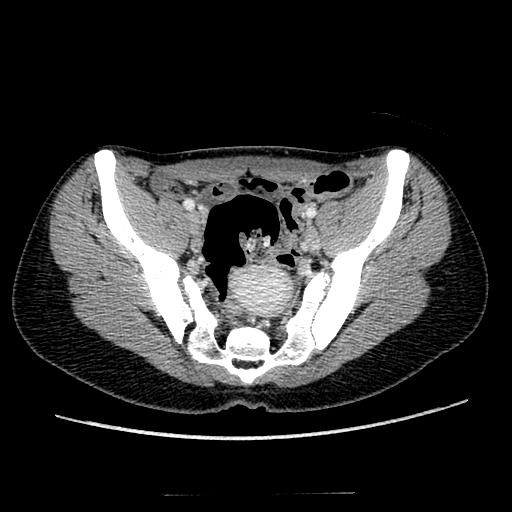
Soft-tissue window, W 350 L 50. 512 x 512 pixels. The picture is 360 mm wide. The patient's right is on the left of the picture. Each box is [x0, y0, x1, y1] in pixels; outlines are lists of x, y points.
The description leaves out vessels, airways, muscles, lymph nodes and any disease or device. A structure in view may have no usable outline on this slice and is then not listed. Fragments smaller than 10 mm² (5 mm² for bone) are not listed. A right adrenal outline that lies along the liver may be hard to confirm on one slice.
Pediatric CT, axial slice, 16 y, girl, IV and oral contrast given.
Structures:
Small intestine: [162, 178, 183, 199]; [205, 181, 233, 200]; [236, 177, 282, 198]. Large intestine: outline 331,168 346,170 352,184 342,196 310,202 301,210 307,232 299,245 303,256 299,268 292,272 268,261 254,261 234,270 229,276 229,292 242,313 232,320 216,301 200,255 202,231 209,208 239,192 254,193 273,201 290,187 309,183 313,177. The uterus and cervix are at outline 255,264 273,266 285,272 291,280 293,288 291,297 286,307 277,315 263,316 253,313 243,307 232,293 231,282 234,274. Skeleton: outline 101,150 109,150 115,158 114,181 118,196 137,236 146,245 168,254 177,264 177,285 188,307 190,298 183,279 189,276 200,289 201,298 216,322 213,329 215,343 219,346 225,344 235,329 255,328 268,338 271,353 286,342 288,322 301,307 307,285 321,273 331,279 335,273 331,266 335,257 357,247 371,231 385,195 388,154 392,150 401,150 408,155 409,162 398,218 391,231 364,260 356,299 335,335 322,349 315,347 311,350 304,361 296,365 276,365 248,383 222,365 201,362 193,357 189,350 193,342 190,335 197,326 193,309 189,310 192,319 183,329 181,342 176,341 152,301 140,262 111,233 104,219 94,162 95,154 with a hole 330,280 331,287 320,305 324,287 with a hole 234,357 262,359 264,363 257,369 237,369 231,364. Outer skin contour: outline 112,144 162,153 222,146 291,146 326,152 353,152 377,146 408,148 425,158 444,178 475,233 488,278 483,315 466,339 409,379 373,397 331,409 272,413 251,407 230,407 213,413 188,415 147,409 110,397 57,369 31,349 14,320 12,289 34,220 54,185 85,153.